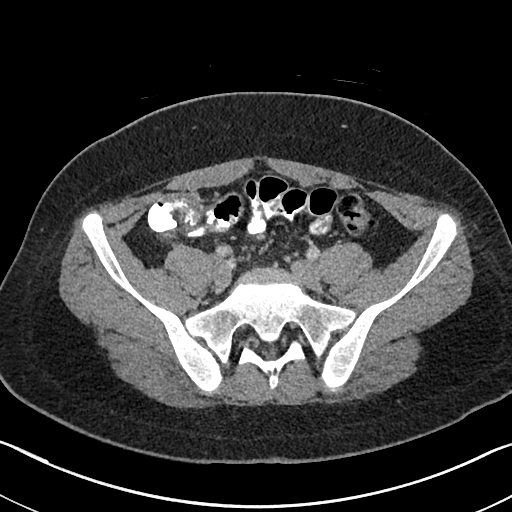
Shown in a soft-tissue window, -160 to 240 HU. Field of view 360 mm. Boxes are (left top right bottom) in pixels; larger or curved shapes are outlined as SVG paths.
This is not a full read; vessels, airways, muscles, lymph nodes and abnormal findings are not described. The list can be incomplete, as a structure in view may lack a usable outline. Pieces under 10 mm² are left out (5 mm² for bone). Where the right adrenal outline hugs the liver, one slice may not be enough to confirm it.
Transverse CT slice, 13-year-old boy, with contrast.
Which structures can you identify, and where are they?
- Large intestine: outline M180 191L198 192L204 204V206L200 208L180 209L177 212L180 221L185 226L203 225L206 232L201 237L184 236L170 242H165L159 239L150 229L147 219L148 211L155 200L161 195Z; outline M343 193H357L364 198L369 211L379 222L380 228L378 231L361 238L353 237L348 233L335 209L336 204Z
- Small intestine: outline M265 174L279 176L293 188L310 190L326 186L335 189L339 197L332 213L330 231L322 236L309 234L308 228L314 218L299 212L291 220L282 215L269 218L263 235L258 237L246 235V225L250 218L248 211L229 231L216 235H207L208 230L202 223L186 225L182 221L178 213L180 211L201 209L242 188L247 180H257Z
- Bones: outline M90 214H97L100 217L110 249L129 284L144 299L174 314L187 334L211 354L221 376L214 389L210 391L202 389L190 377L176 355L164 323L109 274L82 225L84 219Z; outline M274 283H290L310 299L350 310L354 317L346 325L329 332L319 355L302 327L292 319L286 321L271 340L262 338L250 324L241 323L231 334L224 362L201 335L191 334L186 327V320L219 305L240 284Z; outline M295 342L300 346L303 357L299 359H290L284 363L279 370L275 367L272 370L269 369L267 371H264L257 364L250 361L241 364L239 362L244 348H247L252 351L262 360L267 362L275 361L282 357L290 346Z; (270 376 277 387); outline M445 214L454 222L456 233L441 258L424 278L375 316L347 379L333 388L327 385L322 373L331 349L367 308L388 300L405 287L426 252L438 219Z
- Skin surface: outline M228 92L325 94L377 106L424 130L473 174L490 197L510 235V395L440 431L358 457L321 463L200 464L153 457L103 443L34 411L1 385V278L14 260L34 210L55 176L89 145L154 110L192 98Z